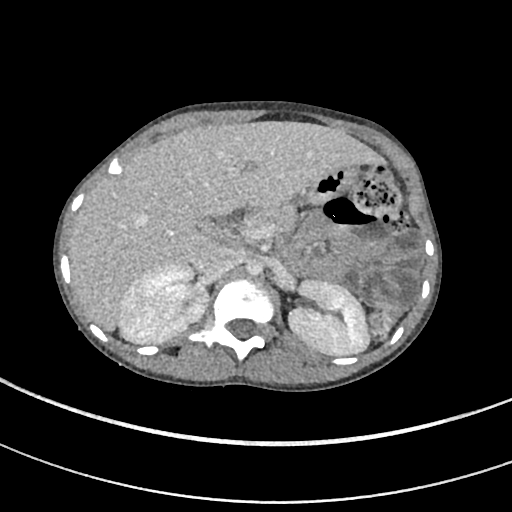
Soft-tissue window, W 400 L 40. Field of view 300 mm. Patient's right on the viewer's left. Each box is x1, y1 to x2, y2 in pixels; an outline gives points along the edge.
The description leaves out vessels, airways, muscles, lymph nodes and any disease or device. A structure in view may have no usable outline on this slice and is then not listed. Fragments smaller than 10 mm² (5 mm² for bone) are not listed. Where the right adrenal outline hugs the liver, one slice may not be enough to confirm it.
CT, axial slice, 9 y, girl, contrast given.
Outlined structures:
The vertebral canal is at x1=228 y1=319 x2=258 y2=339. The liver is at outline [262, 122, 297, 122, 333, 128, 361, 142, 384, 160, 350, 162, 327, 168, 306, 180, 281, 204, 243, 205, 224, 214, 199, 219, 194, 224, 195, 229, 210, 240, 235, 250, 235, 259, 208, 274, 199, 273, 182, 258, 156, 261, 139, 271, 123, 288, 115, 329, 106, 331, 97, 326, 78, 301, 70, 259, 72, 228, 87, 197, 122, 172, 139, 154, 174, 134, 198, 128]. Stomach: outline [347, 165, 357, 165, 358, 174, 355, 181, 341, 193, 312, 205, 302, 203, 294, 198, 300, 189, 314, 177, 326, 171]. Pancreas: x1=242 y1=205 x2=296 y2=236. Duodenum at outline [247, 207, 253, 208, 240, 222, 235, 225, 223, 225, 216, 221, 216, 219, 219, 217, 228, 216, 238, 210]. The small bowel is at outline [341, 196, 347, 196, 359, 211, 388, 226, 394, 236, 406, 236, 415, 228, 419, 230, 423, 266, 419, 294, 410, 309, 388, 300, 368, 305, 354, 291, 336, 281, 292, 275, 274, 253, 276, 247, 294, 233, 304, 210]. Large bowel at outline [370, 164, 386, 164, 392, 169, 395, 175, 395, 183, 403, 194, 402, 207, 408, 213, 412, 222, 411, 229, 406, 233, 395, 234, 392, 231, 392, 227, 388, 223, 383, 222, 377, 214, 363, 211, 354, 203, 351, 193, 352, 187, 361, 179]; x1=367 y1=303 x2=404 y2=343. The right kidney is at outline [168, 261, 181, 261, 189, 265, 193, 275, 208, 292, 209, 301, 202, 319, 159, 345, 125, 340, 118, 330, 125, 290, 141, 273]. The left kidney is at outline [306, 279, 337, 284, 359, 301, 364, 311, 370, 340, 365, 350, 353, 355, 330, 356, 313, 349, 293, 332, 287, 319, 290, 311, 300, 307, 322, 310, 298, 290, 298, 285]. Bone: x1=61 y1=256 x2=69 y2=281; x1=72 y1=194 x2=83 y2=210; x1=90 y1=325 x2=106 y2=341; x1=109 y1=159 x2=121 y2=173; x1=138 y1=346 x2=157 y2=354; outline [240, 280, 252, 284, 266, 296, 272, 308, 271, 316, 265, 322, 258, 322, 248, 317, 236, 317, 224, 324, 223, 326, 240, 341, 243, 342, 253, 336, 258, 336, 263, 340, 262, 347, 254, 346, 242, 358, 239, 358, 235, 350, 228, 345, 217, 341, 213, 341, 208, 345, 204, 341, 190, 338, 192, 334, 210, 330, 214, 326, 214, 303, 218, 294, 225, 285]; x1=334 y1=358 x2=355 y2=364; x1=391 y1=328 x2=403 y2=343; x1=422 y1=281 x2=429 y2=297; x1=426 y1=240 x2=433 y2=255. Body surface (skin): outline [239, 100, 298, 102, 365, 118, 387, 130, 409, 152, 419, 169, 441, 248, 437, 299, 428, 320, 411, 343, 390, 362, 360, 379, 330, 389, 301, 392, 269, 391, 245, 385, 194, 387, 157, 381, 123, 367, 101, 352, 82, 333, 64, 304, 54, 274, 53, 244, 58, 219, 75, 187, 116, 147, 157, 117, 191, 104].